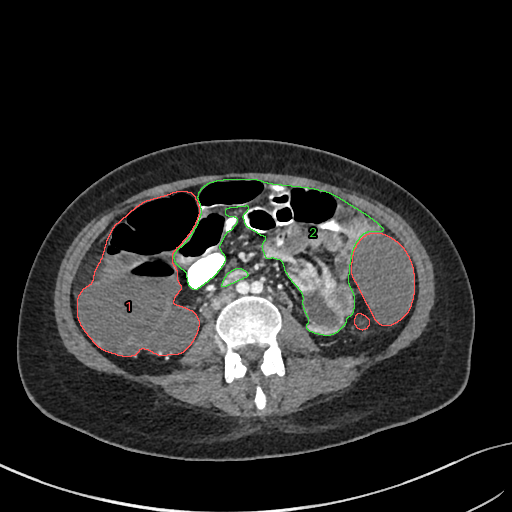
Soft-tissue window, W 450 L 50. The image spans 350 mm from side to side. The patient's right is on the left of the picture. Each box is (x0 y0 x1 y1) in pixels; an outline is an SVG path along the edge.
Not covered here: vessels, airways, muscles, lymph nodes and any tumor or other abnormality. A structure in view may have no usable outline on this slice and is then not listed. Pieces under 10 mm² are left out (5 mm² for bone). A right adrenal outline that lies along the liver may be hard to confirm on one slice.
Axial CT image, 15-year-old female, with contrast.
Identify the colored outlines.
1: large bowel
2: small bowel
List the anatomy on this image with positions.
| Organ or tissue | Where |
|---|---|
| Large bowel | outline M176 191L191 192L199 206L195 225L172 254L181 285L173 302L196 314L199 320L197 333L191 344L178 354L158 355L143 348L131 356L105 351L80 325L78 295L91 283L114 225L142 202Z; outline M369 233H382L397 241L406 251L413 267L414 294L411 306L400 320L391 325H381L374 319L351 274L354 248L359 240Z; (354 313 369 330) |
| Small bowel | outline M223 179H257L323 190L365 213L383 228L382 231L364 233L353 248L348 282L354 295V308L337 332L323 335L306 328L308 318L302 294L288 277L282 262L265 257L261 246L265 237L244 223L242 216L248 208L246 205L225 210L227 215L236 217L237 222L219 246L225 256L221 268L197 289L188 285L186 273L175 263L173 256L198 222L201 213L198 192L207 183Z; outline M235 268H241L245 270L248 275L226 286H221L226 274Z |
| Bone | outline M244 296L263 298L270 302L279 313L281 326L275 340L283 363L282 375L277 373L266 375L262 371L264 352L269 345L254 341L231 349L239 355L246 370L241 377L234 378L230 382L226 380L225 356L228 347L219 335L216 323L225 307Z; (255 387 265 409) |
| Body surface (skin) | outline M238 139L289 142L342 156L390 179L435 217L461 259L475 312L469 374L465 386L452 401L419 419L348 443L296 455L244 461H188L129 451L55 421L32 402L18 369V320L28 275L44 239L60 215L97 180L136 158L181 144Z |